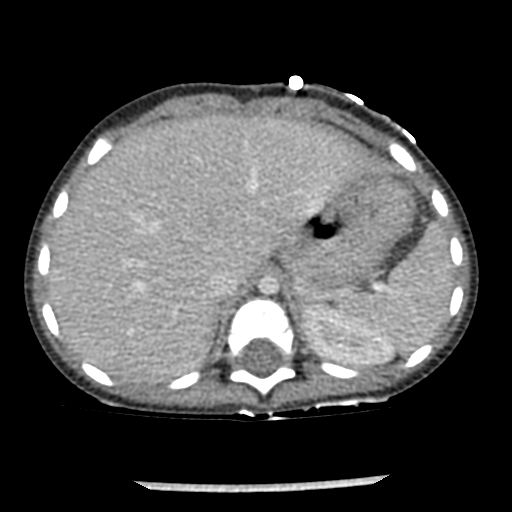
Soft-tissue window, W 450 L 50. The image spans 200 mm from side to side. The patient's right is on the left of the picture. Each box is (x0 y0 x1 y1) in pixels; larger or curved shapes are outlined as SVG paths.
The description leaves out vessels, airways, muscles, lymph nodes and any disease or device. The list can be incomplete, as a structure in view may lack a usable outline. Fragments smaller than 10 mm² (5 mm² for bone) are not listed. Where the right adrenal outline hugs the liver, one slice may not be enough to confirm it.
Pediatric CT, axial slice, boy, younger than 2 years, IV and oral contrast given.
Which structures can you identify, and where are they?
Liver: outline M220 112L277 115L313 122L390 162L395 170L367 173L345 184L269 251L244 281L229 269L211 275L208 290L217 302V321L209 350L194 369L159 383L121 381L84 361L60 329L49 292L54 231L79 185L126 134L156 122Z
Spinal canal: (239 339 283 378)
Pancreas: (272 234 307 264)
Small intestine: outline M334 196L341 215L352 227L373 240L395 242V245L383 265L369 277L341 287L321 290L313 287L306 275L301 260L308 253V247L296 230Z
Left kidney: outline M314 304L333 308L381 334L393 345L395 358L381 365H352L331 361L314 354L306 346L298 322L300 313Z
Spleen: outline M434 220L440 221L447 232L453 264L451 299L442 327L406 357L398 352L387 336L336 308L332 302L349 294L381 289L393 268L416 246Z
Stomach: outline M374 173H386L400 178L409 188L415 202L416 214L410 231L393 240L374 239L357 229L344 217L338 201L337 193L343 187L358 178Z
Bones: (38 244 49 274); (42 304 58 335); (53 191 68 217); (82 363 112 385); (88 138 111 163); (170 372 198 388); (228 300 292 355); outline M281 367L291 369L294 372V375L292 377L278 381L265 393L261 392L256 387L247 382L234 381L230 377L232 373L235 371L245 370L248 373L263 379L267 378Z; (322 362 357 378); (390 144 415 170); (406 345 431 367); (432 190 448 216); (450 237 462 265); (450 287 462 315)
Skin surface: outline M191 82L234 85L280 82L293 90L310 83L328 86L355 103L391 119L431 161L463 209L473 237L478 267L477 297L471 318L459 342L439 366L420 381L381 401L346 400L272 414L242 410L216 417H185L112 405L83 391L57 369L34 332L24 296L26 251L42 202L77 146L103 118L149 92Z